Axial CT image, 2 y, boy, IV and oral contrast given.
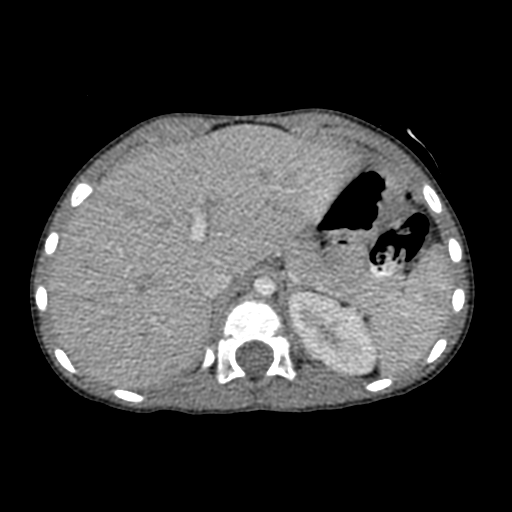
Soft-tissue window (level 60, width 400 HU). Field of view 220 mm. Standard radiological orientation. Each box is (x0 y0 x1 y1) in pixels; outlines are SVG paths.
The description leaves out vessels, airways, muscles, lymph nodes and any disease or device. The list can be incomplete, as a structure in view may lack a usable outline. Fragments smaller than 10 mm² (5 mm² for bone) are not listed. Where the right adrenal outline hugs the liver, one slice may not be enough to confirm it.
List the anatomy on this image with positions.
| Label | Position |
|---|---|
| Spinal canal | outline M250 341L265 342L272 349V362L261 373H250L243 369L236 361V350L242 344Z |
| Liver | outline M236 125L270 127L350 143L360 147L369 159L332 195L308 229L289 238L276 252L238 274L225 287L213 309L201 354L187 370L165 383L145 387L120 385L92 375L60 342L50 310L52 271L70 223L106 175L134 154L164 144L200 138Z |
| Spleen | outline M436 244H442L445 249L450 273V300L443 321L431 345L416 364L393 375H383L380 351L372 336L369 321L398 304L415 266L424 253Z |
| Stomach | outline M375 161L388 164L397 177L395 196L388 211L373 232L352 239L338 251H325L314 240L316 224L346 184L364 166Z |
| Pancreas | outline M305 239L310 240L324 254L353 264L397 290L399 294L395 303L383 311L371 314L297 281L288 269L285 256L293 242Z |
| Large intestine | outline M404 187L412 188L425 203L435 224V235L406 274L398 278H384L370 268L350 260L347 252L355 242L373 237L388 222L396 207L400 191Z |
| Left kidney | outline M297 292L323 296L347 306L361 317L375 349L374 363L369 371L357 375L342 374L323 363L306 348L294 331L289 314V300Z |
| Bones | (36 286 47 309); (45 233 58 254); (55 349 74 372); (71 183 91 206); (114 389 142 401); (203 349 214 366); outline M246 301L265 304L277 316L279 326L273 336L284 338L288 344L287 354L294 372L291 379L277 373L268 375L267 371L274 360L273 349L260 339H250L235 350V361L244 374L223 383L219 381L218 346L221 340L232 337L231 334L224 333L228 316L235 307Z; (367 379 391 391); (423 185 441 212); (427 339 446 362); (448 239 461 261); (452 289 464 311) |
| Skin surface | outline M304 108L350 114L398 138L424 162L451 205L469 249L474 300L465 337L445 367L422 385L393 397L350 407L305 412H135L96 402L70 388L52 369L40 348L32 322L29 286L43 228L74 175L114 138L159 115L182 112L261 114Z |